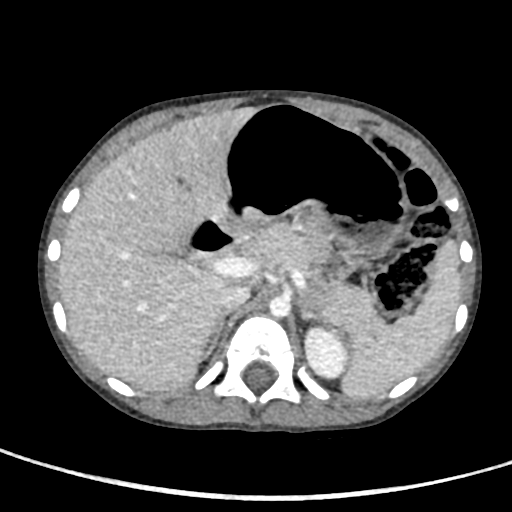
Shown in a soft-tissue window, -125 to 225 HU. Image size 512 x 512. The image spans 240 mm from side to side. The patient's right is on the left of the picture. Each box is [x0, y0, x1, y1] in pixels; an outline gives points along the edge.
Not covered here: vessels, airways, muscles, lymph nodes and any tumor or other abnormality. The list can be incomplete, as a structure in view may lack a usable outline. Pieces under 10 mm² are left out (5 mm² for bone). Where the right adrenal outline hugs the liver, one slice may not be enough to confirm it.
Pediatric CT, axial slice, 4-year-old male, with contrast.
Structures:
- Liver: outline 254,106 233,133 225,150 221,201 225,219 220,221 212,215 204,215 191,228 183,246 171,252 224,283 215,301 216,317 199,346 192,381 177,389 150,390 105,372 88,358 74,338 61,295 62,243 78,203 93,180 141,140 199,116; area 73.7 cm²
- Duodenum: [187, 216, 235, 255]; area 2.8 cm²
- Right adrenal: outline 222,314 224,314 225,318 216,343 207,357 199,362 199,353 201,346 209,331; area 1.1 cm²
- Stomach: outline 282,102 301,106 350,128 394,168 403,190 405,214 401,233 393,244 372,249 350,243 331,232 308,207 273,220 254,216 235,221 225,213 225,159 232,138 256,110; area 40.1 cm²
- Vertebral canal: [244, 360, 273, 389]
- Pancreas: [246, 223, 310, 268]; [322, 285, 385, 333]; area 8.8 cm²
- Small bowel: outline 304,210 312,211 336,239 353,246 356,254 364,259 344,281 326,289 323,304 318,310 298,303 300,294 307,287 304,274 311,268 312,263 308,245 302,235 305,228 299,219; area 7.2 cm²
- Left adrenal: [300, 308, 327, 322]
- Left kidney: [304, 327, 348, 378]; area 3.9 cm²
- Spleen: outline 448,240 457,249 459,294 453,324 445,340 428,361 393,385 370,395 346,393 340,381 350,360 349,335 374,335 396,320 411,315 434,279 438,251; area 17.1 cm²
- Large bowel: outline 372,135 383,138 402,151 429,175 452,220 451,233 437,248 426,285 406,311 392,318 383,315 376,305 370,290 370,277 408,246 405,234 412,210 398,170 373,143; area 14.7 cm²
- Bone: [48, 240, 60, 260]; [53, 302, 66, 330]; [62, 189, 79, 212]; [108, 378, 133, 395]; [196, 362, 222, 389]; outline 253,317 273,320 285,332 289,350 293,354 291,380 299,396 298,401 280,397 273,397 265,402 260,401 261,396 279,376 272,363 260,357 248,362 239,373 241,380 255,397 254,401 250,402 238,395 218,394 215,391 228,371 226,354 232,338 238,328; [298, 367, 328, 399]; [389, 377, 416, 397]; [446, 198, 458, 210]; [455, 305, 467, 330]; [459, 241, 472, 261]
- Body surface (skin): outline 233,90 318,92 352,98 381,108 414,127 433,145 467,198 481,249 481,288 471,329 444,374 411,404 380,423 358,429 292,434 194,431 154,425 127,415 94,392 71,368 50,332 38,287 38,246 48,208 71,171 111,127 132,112 172,98